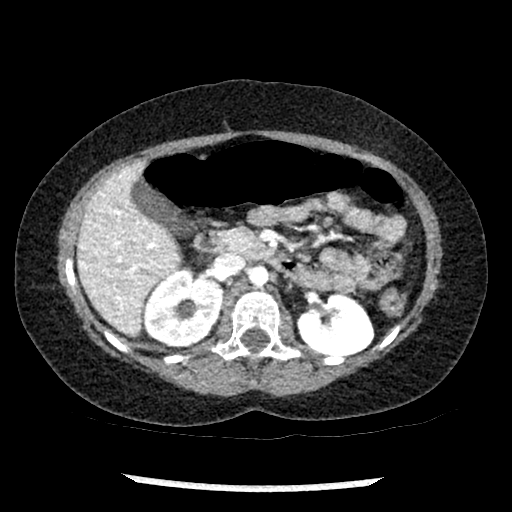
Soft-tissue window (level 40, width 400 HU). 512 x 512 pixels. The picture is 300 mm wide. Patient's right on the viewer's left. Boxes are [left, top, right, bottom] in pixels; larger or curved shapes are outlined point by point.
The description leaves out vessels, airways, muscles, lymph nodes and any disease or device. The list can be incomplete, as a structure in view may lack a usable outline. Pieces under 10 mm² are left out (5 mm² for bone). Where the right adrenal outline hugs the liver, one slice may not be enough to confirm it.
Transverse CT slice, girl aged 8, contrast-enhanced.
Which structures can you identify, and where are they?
- Liver: outline 141,159 148,160 129,186 129,199 139,212 169,236 179,252 182,267 166,275 150,291 142,309 141,334 132,338 111,326 91,303 78,274 76,248 84,212 93,194 114,172
- Gallbladder: outline 137,178 140,178 158,192 196,224 197,230 191,238 182,241 174,239 160,225 136,207 130,196 130,187
- Large intestine: outline 257,138 305,144 386,170 400,184 406,198 405,205 401,209 389,209 356,190 334,189 282,205 264,203 184,210 141,176 148,163 159,156 181,151 202,155; [368, 251, 402, 275]; [378, 282, 408, 318]
- Right kidney: outline 185,269 191,270 193,280 188,293 177,306 179,317 187,318 194,312 198,292 207,282 219,284 223,290 223,297 217,319 207,335 191,345 173,347 156,341 147,333 143,321 144,310 149,296 158,284 175,272
- Duodenum: [193, 228, 228, 253]; outline 267,253 285,256 293,259 297,262 297,266 294,270 290,272 281,272 265,261 257,261 250,259
- Pancreas: [221, 227, 266, 255]
- Small intestine: outline 339,191 354,192 357,203 368,210 384,214 400,212 407,217 408,228 402,240 391,249 374,251 366,260 367,272 374,277 391,273 405,260 406,270 402,276 376,290 358,294 302,287 285,274 294,272 301,263 316,265 321,250 328,245 355,253 374,236 351,229 326,212 291,225 258,226 245,219 250,209 261,205 280,207
- Left kidney: outline 334,293 351,297 369,315 374,330 373,339 366,348 359,352 350,355 322,353 310,347 299,333 297,320 307,310 315,309 325,324 330,321 333,311 327,300
- Bones: [66, 260, 74, 285]; [105, 332, 126, 351]; [164, 355, 183, 363]; outline 252,292 263,292 269,295 276,303 280,322 278,325 279,340 285,347 297,350 300,353 298,356 280,359 270,355 259,355 270,342 270,337 259,325 257,315 254,315 251,320 255,324 243,331 239,338 249,352 248,354 225,359 212,350 219,343 224,344 231,337 233,331 232,314 236,304 244,295; [324, 356, 343, 364]; [380, 327, 399, 347]
- Skin surface: outline 235,79 320,86 360,98 418,135 445,162 469,194 485,239 485,296 461,356 447,375 422,396 387,411 345,419 298,421 250,412 197,427 150,425 118,417 85,400 51,368 28,335 16,302 14,259 22,216 47,172 90,131 137,104 184,88